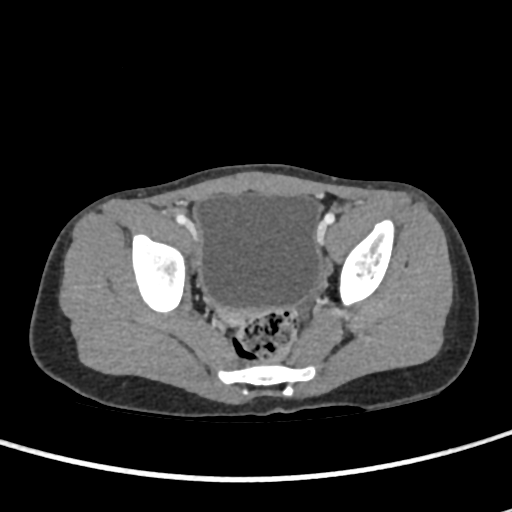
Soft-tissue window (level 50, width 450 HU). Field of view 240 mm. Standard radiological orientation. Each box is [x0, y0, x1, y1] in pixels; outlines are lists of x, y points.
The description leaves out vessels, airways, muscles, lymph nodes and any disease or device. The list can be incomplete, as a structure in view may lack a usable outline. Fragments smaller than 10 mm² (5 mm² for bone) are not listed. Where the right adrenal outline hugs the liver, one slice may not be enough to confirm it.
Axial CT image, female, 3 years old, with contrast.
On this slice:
Urinary bladder: outline 246,193 304,195 321,205 314,232 315,243 322,253 321,277 316,288 295,305 224,308 208,297 202,285 199,275 200,236 193,220 192,206 210,196 234,198; about 29.1 cm² on this slice. Uterus and cervix at [216, 307, 255, 326]; about 1.1 cm² on this slice. Rectum: outline 269,310 286,310 297,316 299,328 293,348 286,359 266,361 253,366 244,365 234,350 231,334 254,316; about 6.4 cm² on this slice. The skeleton is at outline 139,234 174,248 183,259 184,284 182,295 178,304 167,312 160,312 151,308 140,293 132,261 133,238; [218, 365, 315, 385]; outline 384,220 389,220 392,223 393,238 390,258 383,277 368,296 347,305 343,302 340,294 340,278 344,263 352,250 368,236 375,225. Outer skin contour at outline 240,164 284,164 344,178 400,182 421,190 443,209 469,256 479,305 477,335 471,355 445,389 425,399 383,409 333,407 277,415 169,419 107,408 72,391 41,369 30,348 30,322 46,260 66,224 81,210 110,194 161,184 211,168.